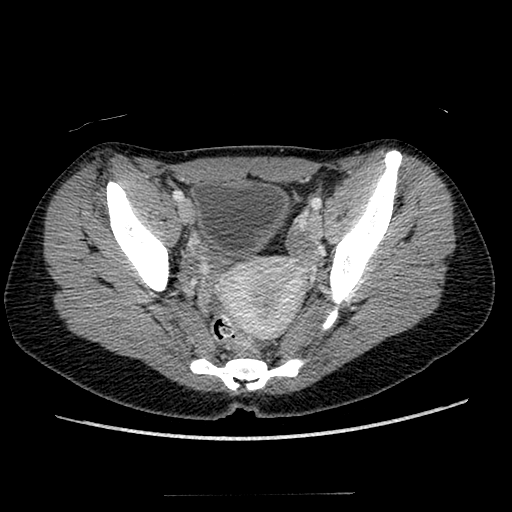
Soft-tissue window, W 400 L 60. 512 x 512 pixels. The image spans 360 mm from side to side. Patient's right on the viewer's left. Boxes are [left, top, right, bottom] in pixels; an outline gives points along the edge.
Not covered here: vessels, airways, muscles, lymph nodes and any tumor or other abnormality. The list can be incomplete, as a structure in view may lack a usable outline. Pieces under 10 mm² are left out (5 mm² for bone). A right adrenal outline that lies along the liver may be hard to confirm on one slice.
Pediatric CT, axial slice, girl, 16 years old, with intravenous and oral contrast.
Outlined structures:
Gonads (ovaries): [181, 251, 203, 278]; [286, 227, 316, 256]; 6.0 cm². The urinary bladder is at outline 202,181 230,184 260,182 276,186 289,199 285,218 259,251 246,259 233,260 210,247 199,232 190,189 192,184; 29.2 cm². Large intestine: [210, 314, 243, 343]; 3.4 cm². The uterus and cervix are at outline 265,256 292,258 305,265 311,274 309,289 301,308 283,333 269,342 248,337 226,312 218,296 219,281 227,270 236,264; 29.3 cm². The bones are at outline 111,182 121,187 138,219 163,244 167,251 167,280 165,286 160,290 151,288 142,280 116,241 110,226 106,194 106,188; outline 239,358 260,360 269,369 277,368 289,360 299,360 302,363 295,375 272,376 261,387 256,389 249,389 247,387 248,381 246,379 238,378 234,380 237,386 234,389 231,389 219,377 205,373 195,373 190,367 195,360 206,360 216,367 222,368 229,361; [324, 312, 336, 327]; outline 391,151 401,155 401,162 397,170 389,224 383,238 370,256 361,275 362,281 352,296 347,300 337,301 330,284 336,247 364,210 385,169 384,159. Skin surface: outline 382,139 399,140 413,146 453,181 473,215 493,267 495,291 484,323 462,344 416,375 368,399 311,415 263,419 239,411 216,421 196,421 153,415 99,397 46,368 16,342 3,297 14,255 45,192 70,164 90,148 106,142 120,142 167,151 250,144 330,150.